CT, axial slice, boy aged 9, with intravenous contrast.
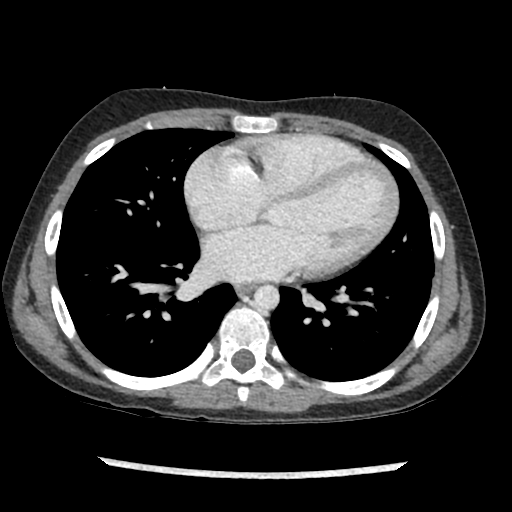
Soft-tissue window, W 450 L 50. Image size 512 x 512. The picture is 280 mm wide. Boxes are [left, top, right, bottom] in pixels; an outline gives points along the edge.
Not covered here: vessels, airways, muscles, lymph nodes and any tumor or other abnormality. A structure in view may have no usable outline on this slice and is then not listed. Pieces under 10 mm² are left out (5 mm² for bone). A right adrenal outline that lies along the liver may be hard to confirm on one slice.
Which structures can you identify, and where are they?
Spinal canal: [231, 349, 255, 371]
Right lung: outline 169,128 226,132 229,135 197,154 183,176 183,203 197,239 199,256 191,269 182,276 177,275 172,283 143,281 134,277 134,281 128,280 130,273 120,263 113,265 116,271 109,276 109,283 122,281 125,286 136,290 137,296 156,294 156,306 165,306 170,300 195,300 199,303 199,298 207,291 223,284 232,288 236,299 190,363 164,375 133,375 105,363 82,340 60,289 56,253 66,205 87,168 117,144 141,132 with a hole 113,197 131,199 134,203 129,206 134,214 130,217 125,207 115,202 with a hole 140,198 148,202 148,210 135,203 with a hole 179,261 184,264 183,270 159,266 with a hole 161,308 172,315 170,322 159,316 with a hole 144,309 152,310 146,320 141,317 with a hole 131,311 138,315 124,323 125,315
Left lung: outline 373,150 383,153 407,171 425,205 433,261 429,294 409,340 386,365 356,379 321,379 301,371 284,356 272,330 272,315 282,299 280,290 292,288 298,292 303,306 319,313 321,316 317,319 328,328 332,322 327,317 327,305 309,289 309,285 333,280 360,265 392,231 400,215 400,186 392,170 with a hole 342,283 348,287 353,299 365,299 368,294 357,290 371,285 376,294 370,300 376,303 378,312 367,306 357,306 360,314 356,318 344,316 342,304 327,301 327,294 with a hole 307,315 315,321 305,326 301,321
Heart: outline 276,132 311,132 344,140 379,161 395,181 398,208 393,223 369,251 336,273 303,280 246,281 220,272 202,252 184,192 184,181 191,164 203,152 221,142
Esophagus: [235, 284, 256, 295]
Bones: [44, 211, 61, 254]; outline 54,286 59,292 71,319 74,329 73,335 71,337 69,337 63,331 55,316 51,301 51,290; [84, 139, 113, 164]; outline 208,344 210,344 212,347 213,355 197,377 170,386 150,390 132,389 112,381 103,371 105,369 109,369 129,376 142,378 157,378 167,376 179,372 192,364 202,354; outline 242,308 260,316 265,322 268,339 264,359 281,374 283,379 283,383 277,389 261,379 241,382 226,377 212,385 202,381 206,371 220,357 222,323 233,310 with a hole 242,347 249,349 256,360 255,365 243,374 236,370 230,362 232,355; [234, 116, 276, 132]; [238, 387, 248, 401]; [272, 346, 282, 360]; outline 391,369 393,369 394,372 385,382 378,387 364,393 346,395 335,393 322,387 322,385 325,382 335,383 360,380; [379, 144, 409, 167]; outline 435,297 437,297 438,299 438,308 435,319 425,339 420,345 416,347 414,341 416,330 426,308; [430, 212, 445, 257]
Skin surface: outline 138,88 196,90 250,100 351,96 385,102 416,120 436,142 451,168 465,204 481,265 485,293 484,325 479,343 465,366 441,390 412,409 378,417 321,423 240,424 176,419 113,407 72,393 47,378 16,343 1,298 1,270 38,181 66,134 108,96